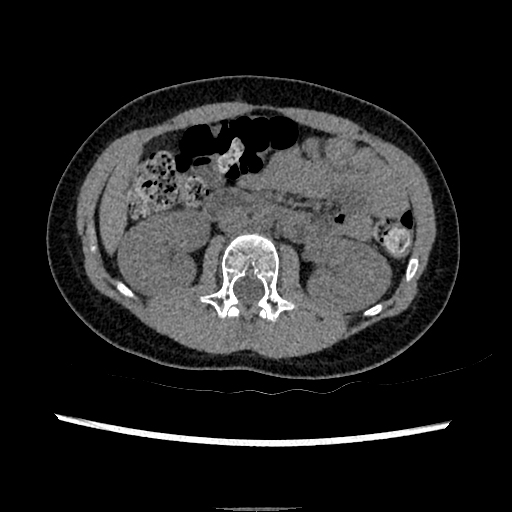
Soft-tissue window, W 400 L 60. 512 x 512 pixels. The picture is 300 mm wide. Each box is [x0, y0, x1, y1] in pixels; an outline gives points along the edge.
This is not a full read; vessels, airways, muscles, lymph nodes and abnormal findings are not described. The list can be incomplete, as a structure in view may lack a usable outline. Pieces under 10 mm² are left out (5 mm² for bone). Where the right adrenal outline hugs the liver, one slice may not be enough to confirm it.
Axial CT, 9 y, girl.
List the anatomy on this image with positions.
Vertebral canal at outline 248,276 258,279 263,289 261,297 258,300 251,303 245,303 240,301 235,294 236,282 240,278. The liver is at outline 139,146 141,147 139,157 125,188 124,228 115,249 111,253 108,253 102,241 99,225 99,211 102,196 108,180 117,165. Duodenum at outline 223,188 241,190 258,198 287,208 289,210 289,215 282,220 266,209 253,208 229,211 215,219 212,219 203,212 204,204 212,193. Small bowel at outline 199,158 207,158 212,162 218,175 225,181 224,184 220,187 212,189 206,181 193,170 193,162 194,160; outline 310,137 348,138 357,146 372,149 401,179 408,206 397,217 373,216 372,234 367,240 339,235 320,235 303,243 288,239 282,226 293,212 330,214 341,207 340,202 272,189 248,190 236,182 260,173 272,154 299,146. Large bowel at outline 240,114 288,116 298,125 297,141 287,149 268,151 260,171 234,180 224,178 209,157 195,157 191,161 191,171 209,189 200,205 178,204 136,220 130,218 127,207 130,183 136,168 150,153 157,150 176,152 180,132 191,124 214,123; outline 407,208 411,210 413,215 414,229 412,243 409,252 404,257 396,259 391,256 375,238 374,224 382,218 395,220. Right kidney: outline 173,210 200,212 209,222 210,232 206,242 187,253 195,264 194,277 185,288 175,293 141,293 124,279 117,261 118,247 123,236 133,226 151,216. Left kidney at outline 322,237 340,237 359,242 387,261 391,271 389,285 377,300 361,309 344,311 331,309 313,299 307,284 316,264 305,253 304,248 308,243. Bone at [118, 284, 132, 295]; outline 253,234 272,243 278,259 276,291 293,307 282,310 272,320 262,317 260,312 263,308 258,303 265,293 264,284 258,277 241,275 232,286 237,300 237,303 232,305 238,313 233,316 226,314 222,317 211,303 202,301 201,298 221,289 223,284 222,260 228,246 239,236; [365, 305, 381, 314]; [406, 259, 417, 279]. Body surface (skin) at outline 232,75 303,80 375,104 405,122 428,148 441,170 453,200 459,230 455,281 434,322 410,346 385,363 348,377 310,380 287,379 242,369 170,367 129,353 103,339 73,311 56,285 46,247 48,214 60,178 85,140 115,111 144,94 183,82.